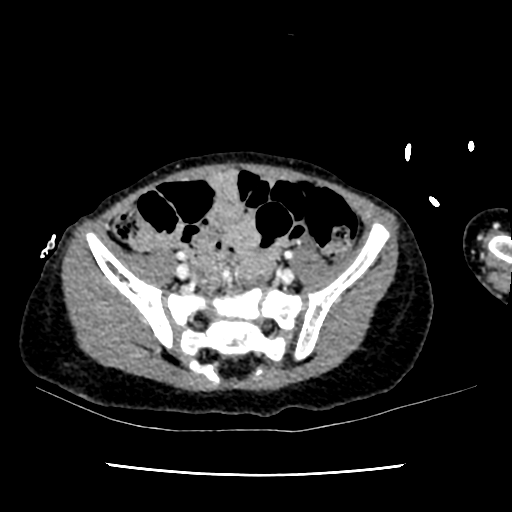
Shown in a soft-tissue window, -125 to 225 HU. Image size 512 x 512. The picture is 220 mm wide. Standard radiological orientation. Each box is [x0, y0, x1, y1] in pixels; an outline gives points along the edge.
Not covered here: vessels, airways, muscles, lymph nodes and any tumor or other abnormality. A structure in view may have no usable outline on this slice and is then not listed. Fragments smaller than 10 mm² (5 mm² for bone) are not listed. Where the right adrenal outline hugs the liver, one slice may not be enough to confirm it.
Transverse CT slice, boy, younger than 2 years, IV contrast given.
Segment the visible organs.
| Organ or tissue | Where |
|---|---|
| Small bowel | outline 229,168 246,169 260,177 243,203 245,214 270,199 275,179 312,182 314,185 306,191 303,199 303,223 307,235 284,251 266,283 243,287 237,278 238,262 229,261 223,266 218,289 210,294 190,277 189,259 184,251 160,246 142,253 129,245 140,231 134,202 139,194 162,181 204,178 |
| Large bowel | outline 127,207 131,207 133,209 139,228 137,233 130,241 128,243 124,243 112,234 111,227 116,216; outline 263,176 269,176 271,178 269,197 264,203 245,213 244,206 246,200 252,190 260,183; outline 319,184 338,191 349,202 359,218 357,238 344,260 336,266 332,265 321,253 305,224 306,194 311,188 |
| Bone | outline 88,233 92,233 132,276 159,291 159,301 172,331 171,347 167,347 157,338 142,313 106,277 89,246 86,236; outline 191,295 202,298 204,300 204,306 197,308 189,314 186,318 185,323 183,325 180,325 175,321 168,307 170,297 176,296 186,298; outline 220,320 248,322 256,326 267,339 282,338 285,344 281,357 276,360 269,357 263,351 253,349 242,353 223,353 211,346 200,346 192,355 182,350 180,344 182,334 185,331 189,329 195,333 205,334 213,323; [190, 361, 219, 382]; outline 255,288 259,289 262,293 257,304 259,315 255,318 246,319 238,316 221,315 218,313 213,304 213,301 216,298 233,298 249,292; outline 273,292 279,292 286,296 297,297 301,301 301,308 293,318 293,326 290,329 285,329 281,327 274,318 262,315 262,302 267,295; outline 376,223 382,225 388,232 387,239 363,273 346,287 331,304 320,326 312,350 304,357 298,359 295,353 308,308 309,297 336,280 354,262 365,245 373,225; [488, 236, 510, 262] |
| Body surface (skin) | outline 216,152 259,152 306,162 343,184 382,200 407,223 425,262 433,309 421,352 403,378 388,391 327,411 295,409 267,417 128,411 102,407 75,397 42,380 27,365 20,349 22,316 44,259 58,247 65,230 110,196 155,172 187,158; outline 490,210 510,216 508,220 511,236 511,282 510,292 507,293 496,293 485,287 472,272 464,253 464,236 469,224 478,215 |